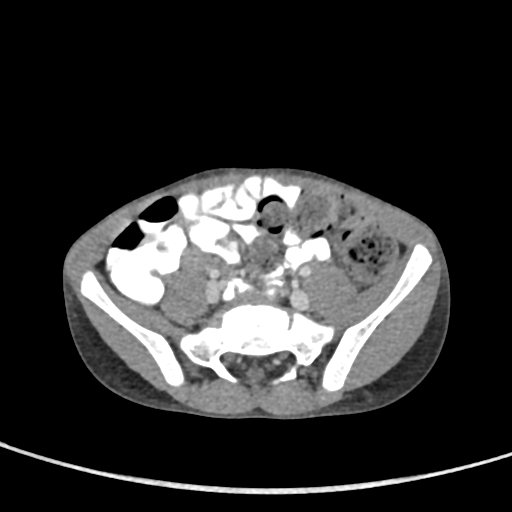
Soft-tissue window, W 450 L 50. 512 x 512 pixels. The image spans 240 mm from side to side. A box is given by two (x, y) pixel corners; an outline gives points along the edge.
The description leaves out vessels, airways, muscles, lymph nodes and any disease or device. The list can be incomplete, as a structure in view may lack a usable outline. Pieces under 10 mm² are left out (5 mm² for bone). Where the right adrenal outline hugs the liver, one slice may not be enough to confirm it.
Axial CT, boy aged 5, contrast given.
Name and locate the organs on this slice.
Large intestine: outline (134, 218) (145, 233) (145, 237) (136, 247) (121, 256) (118, 268) (121, 272) (133, 276) (156, 276) (161, 278) (164, 284) (163, 295) (154, 304) (142, 304) (126, 297) (111, 281) (105, 267) (105, 254) (110, 242); outline (304, 188) (346, 194) (394, 234) (398, 241) (397, 258) (386, 277) (372, 284) (356, 282) (348, 275) (325, 236) (301, 237) (289, 227) (285, 228) (281, 242) (286, 248) (285, 253) (272, 271) (258, 273) (245, 266) (244, 248) (262, 234) (255, 223) (258, 201) (269, 194) (277, 194) (288, 207) (294, 208)
Small intestine: outline (256, 174) (271, 176) (283, 186) (300, 186) (301, 190) (293, 207) (275, 192) (257, 200) (254, 225) (260, 233) (241, 251) (247, 270) (267, 275) (279, 266) (288, 250) (283, 242) (287, 229) (303, 239) (324, 237) (331, 246) (329, 259) (305, 263) (286, 279) (289, 294) (268, 298) (245, 291) (223, 302) (222, 294) (228, 283) (217, 267) (198, 273) (179, 269) (166, 274) (141, 275) (120, 269) (121, 258) (147, 237) (136, 217) (147, 203) (165, 194) (204, 191)
Bones: outline (88, 271) (94, 275) (103, 291) (122, 313) (140, 326) (159, 334) (167, 342) (183, 376) (183, 381) (179, 385) (172, 385) (167, 382) (148, 349) (130, 331) (81, 292) (81, 282) (84, 274); outline (246, 304) (270, 305) (285, 311) (289, 317) (289, 329) (293, 315) (297, 313) (316, 324) (331, 327) (333, 334) (307, 365) (298, 363) (296, 355) (290, 350) (261, 355) (224, 352) (219, 356) (219, 361) (235, 379) (232, 382) (212, 368) (194, 362) (180, 343) (183, 337) (198, 334) (207, 327) (219, 328) (223, 314); (275, 368)-(295, 382); outline (417, 244) (422, 245) (431, 257) (427, 269) (411, 290) (369, 335) (352, 362) (343, 385) (333, 391) (326, 389) (323, 386) (324, 372) (345, 331) (365, 319) (388, 297) (400, 279)
Skin surface: outline (218, 167) (291, 167) (318, 172) (403, 209) (432, 231) (448, 271) (449, 318) (435, 362) (413, 389) (383, 407) (360, 413) (298, 419) (220, 418) (135, 403) (110, 390) (93, 375) (76, 348) (66, 314) (63, 269) (70, 248) (89, 228) (119, 208) (151, 196) (186, 176)